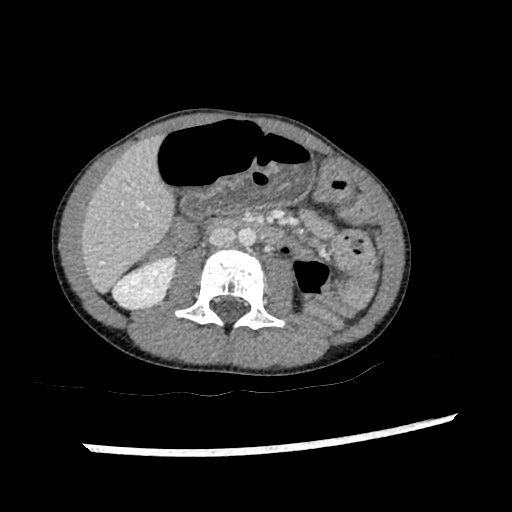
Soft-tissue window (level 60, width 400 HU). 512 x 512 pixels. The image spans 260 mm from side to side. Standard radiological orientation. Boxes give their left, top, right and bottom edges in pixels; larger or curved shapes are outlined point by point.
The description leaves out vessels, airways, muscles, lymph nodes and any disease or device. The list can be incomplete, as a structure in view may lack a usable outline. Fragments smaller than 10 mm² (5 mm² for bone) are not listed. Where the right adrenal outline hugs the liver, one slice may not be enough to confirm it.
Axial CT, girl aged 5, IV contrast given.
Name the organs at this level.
Liver, right kidney, large intestine, small intestine and duodenum.
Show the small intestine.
Outline (225, 117) (257, 120) (269, 131) (306, 145) (315, 161) (315, 181) (305, 197) (306, 203) (338, 225) (361, 228) (370, 235) (379, 254) (380, 273) (372, 298) (355, 316) (340, 315) (319, 301) (302, 298) (294, 282) (290, 262) (279, 256) (274, 247) (290, 231) (323, 260) (331, 259) (331, 251) (288, 210) (271, 207) (238, 217) (212, 215) (201, 224) (180, 210) (180, 196) (160, 178) (157, 171) (156, 152) (160, 141) (172, 129).
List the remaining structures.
- Liver: outline (157, 134) (163, 135) (154, 153) (155, 171) (171, 193) (174, 206) (171, 218) (163, 236) (100, 293) (88, 276) (82, 256) (81, 231) (87, 208) (112, 164) (127, 149)
- Right kidney: left=112, top=256, right=175, bottom=308
- Large intestine: outline (176, 215) (186, 216) (195, 223) (198, 231) (198, 238) (195, 243) (180, 254) (167, 254) (139, 264) (138, 261) (140, 258) (162, 239) (170, 226) (172, 218); outline (310, 301) (317, 302) (343, 318) (347, 321) (347, 324) (342, 328) (337, 328) (319, 319) (304, 314) (302, 312) (302, 307) (305, 302); outline (326, 157) (334, 159) (363, 191) (375, 212) (378, 222) (376, 225) (343, 223) (327, 205) (312, 199) (311, 195) (317, 182) (320, 164); left=372, top=227, right=383, bottom=253
- Duodenum: outline (213, 217) (237, 218) (251, 224) (263, 224) (273, 226) (282, 229) (284, 233) (277, 242) (270, 244) (261, 241) (257, 237) (256, 231) (250, 227) (246, 227) (235, 231) (229, 227) (220, 225) (206, 232) (205, 223) (208, 219)
- Bones: outline (221, 250) (240, 251) (258, 261) (264, 284) (263, 308) (271, 316) (282, 320) (284, 322) (282, 326) (263, 326) (256, 329) (246, 325) (235, 327) (236, 322) (250, 311) (251, 305) (240, 296) (227, 294) (215, 295) (208, 302) (209, 308) (221, 320) (221, 325) (213, 322) (201, 324) (175, 314) (177, 310) (189, 308) (197, 301) (206, 262)
- Skin surface: outline (191, 107) (270, 112) (271, 115) (297, 121) (366, 167) (389, 191) (403, 216) (409, 236) (409, 277) (395, 315) (363, 349) (332, 365) (294, 375) (252, 376) (175, 369) (144, 361) (115, 347) (87, 325) (71, 306) (59, 283) (52, 256) (54, 218) (66, 190) (90, 160) (119, 139) (152, 120) (190, 110)